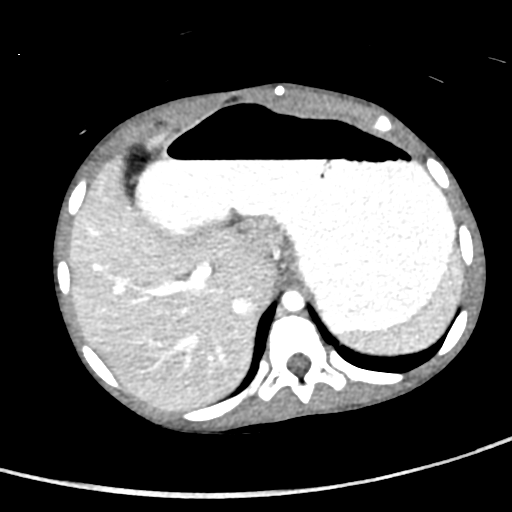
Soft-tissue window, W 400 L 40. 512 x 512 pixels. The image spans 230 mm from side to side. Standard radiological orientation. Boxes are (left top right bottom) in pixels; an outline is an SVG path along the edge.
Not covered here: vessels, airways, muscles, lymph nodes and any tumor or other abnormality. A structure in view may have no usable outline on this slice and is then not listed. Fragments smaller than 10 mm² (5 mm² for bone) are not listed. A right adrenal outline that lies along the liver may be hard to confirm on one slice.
Axial CT, 5 y, female, contrast given.
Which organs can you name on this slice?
Liver, stomach, small intestine, right and left lungs, spinal canal and spleen.
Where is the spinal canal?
At (288 353 310 373).
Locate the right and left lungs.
Outline M273 304L275 310L267 332L265 348L259 360L254 375L251 380L245 386L242 387L241 385L252 363L258 323L263 313Z; outline M310 309L313 310L326 329L340 344L360 354L393 357L419 352L438 341H440V345L428 360L404 372L365 369L344 359L332 345L324 340L311 315Z.
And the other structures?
Liver: outline M118 155L121 157L120 185L125 199L157 232L181 242L213 228H227L239 240L268 257L275 266L273 290L255 314L251 354L245 373L227 394L210 403L173 410L141 398L126 387L96 353L80 326L71 281L72 229L93 182Z; (145 132 168 146)
Stomach: outline M244 100L258 101L289 112L343 118L401 144L414 155L444 195L455 226L445 270L431 296L418 310L389 327L335 334L327 326L307 288L288 275L293 250L286 233L275 220L231 212L189 238L174 239L141 215L136 201L138 182L164 148L210 111Z
Small intestine: (233 219 282 250)
Spleen: outline M456 248L459 251L462 266L459 294L446 326L432 342L413 351L373 354L357 350L340 339V336L345 334L387 330L414 316L435 293Z
Bones: (57 261 69 293); (68 181 85 214); outline M84 346L90 348L101 360L113 376L117 383V386L110 385L94 371L84 356L82 350Z; outline M291 315L302 317L312 324L324 349L326 363L345 379L341 389L337 390L325 382H316L306 403L288 385L282 386L268 400L262 399L256 390L220 416L208 420H190L184 416L194 410L233 398L248 389L263 360L267 363L268 370L259 383L261 386L272 370L269 345L273 325L280 318Z with a hole M300 351L311 360V366L304 377V386L298 384L297 378L286 367L288 358Z; outline M332 351H334L344 361L357 368L374 372L398 374L402 377L400 380L390 384H373L360 380H353L343 371L333 366L330 361V353Z; (374 116 391 131); (427 159 449 187); outline M463 311L467 315L466 324L462 334L448 351L440 354L439 352L450 329L456 318Z; (459 226 472 264)
Skin surface: outline M272 83L332 90L376 104L402 122L443 161L462 190L481 237L485 257L481 308L469 337L443 367L415 388L373 407L348 413L308 415L225 433H192L165 428L136 414L106 391L85 367L70 339L53 278V244L60 208L72 178L93 147L131 116L178 98L237 92Z